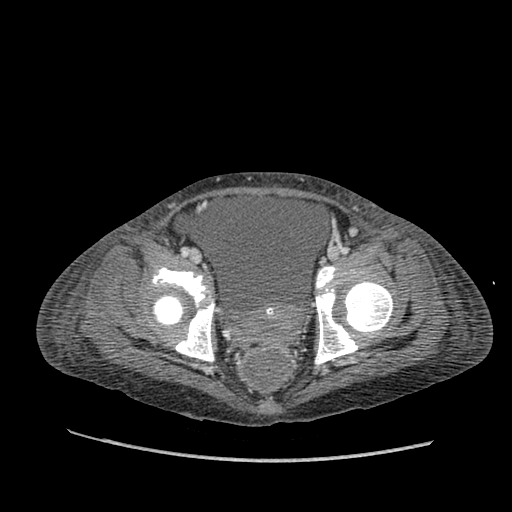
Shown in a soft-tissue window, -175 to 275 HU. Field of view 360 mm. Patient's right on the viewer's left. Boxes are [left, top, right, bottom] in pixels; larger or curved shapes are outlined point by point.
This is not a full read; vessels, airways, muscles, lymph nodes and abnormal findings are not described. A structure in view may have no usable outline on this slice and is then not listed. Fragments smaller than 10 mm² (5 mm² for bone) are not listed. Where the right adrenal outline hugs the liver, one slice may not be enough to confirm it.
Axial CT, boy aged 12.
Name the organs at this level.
Right femoral head, urinary bladder, rectum and left femoral head.
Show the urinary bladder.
Outline 271,302 286,302 305,310 305,328 297,340 292,343 246,344 238,343 231,338 226,328 226,316 247,312.
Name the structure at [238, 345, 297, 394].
Rectum.
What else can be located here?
Right femoral head: [154, 298, 181, 323]
Left femoral head: [345, 282, 392, 331]
Other bones: outline 163,268 180,272 191,272 196,277 200,276 201,283 204,287 204,297 198,302 196,302 194,298 181,286 168,283 159,279 155,281 154,278; outline 212,304 213,311 211,315 210,325 210,341 213,355 212,360 209,361 197,357 192,357 178,351 176,346 179,342 184,341 187,338 188,327 192,319 200,310 203,310; [316, 266, 334, 288]; outline 327,289 332,290 335,296 331,307 331,317 333,321 347,332 357,348 350,353 318,363 316,362 316,356 318,352 320,330 316,298 323,294
Skin surface: outline 238,172 289,172 322,178 425,231 463,268 485,301 493,331 486,355 457,375 374,407 309,421 259,427 191,419 72,377 52,366 38,345 36,323 43,299 59,275 103,236 166,197 204,178